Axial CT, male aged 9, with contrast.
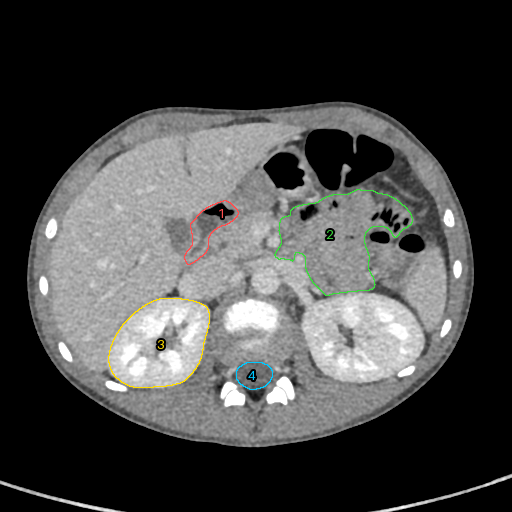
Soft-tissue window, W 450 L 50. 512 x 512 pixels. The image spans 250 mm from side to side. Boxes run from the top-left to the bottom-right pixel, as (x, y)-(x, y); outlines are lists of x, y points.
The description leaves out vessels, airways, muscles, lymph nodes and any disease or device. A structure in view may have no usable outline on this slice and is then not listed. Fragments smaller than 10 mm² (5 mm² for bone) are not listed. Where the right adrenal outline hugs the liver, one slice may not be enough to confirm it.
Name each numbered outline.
1: duodenum
2: small intestine
3: right kidney
4: spinal canal
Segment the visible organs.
Liver: outline (253, 123) (289, 124) (305, 129) (268, 149) (222, 197) (190, 217) (171, 215) (162, 221) (171, 250) (182, 257) (174, 283) (166, 291) (140, 304) (120, 322) (107, 345) (104, 369) (95, 370) (87, 366) (74, 353) (59, 329) (49, 275) (56, 236) (72, 201) (104, 168) (136, 146) (169, 136)
Right kidney: outline (159, 298) (188, 299) (207, 307) (209, 323) (201, 358) (193, 372) (180, 383) (129, 386) (116, 378) (110, 369) (110, 346) (122, 324) (135, 311)
Gallbladder: (165, 217)-(190, 251)
Duodenum: outline (223, 200) (230, 202) (237, 209) (237, 216) (229, 223) (215, 229) (208, 238) (208, 248) (206, 252) (194, 262) (187, 264) (184, 259) (184, 255) (192, 244) (190, 223) (206, 207)
Pancreas: outline (259, 211) (267, 212) (271, 216) (270, 221) (254, 222) (248, 228) (249, 235) (261, 245) (262, 250) (259, 254) (243, 257) (227, 257) (218, 255) (211, 250) (210, 238) (214, 232) (229, 226) (243, 216)
Stomach: outline (279, 148) (296, 151) (307, 165) (311, 180) (308, 193) (300, 199) (280, 196) (268, 209) (259, 209) (240, 215) (236, 205) (228, 199) (228, 194) (259, 160)
Spinal canal: (236, 362)-(272, 389)
Small intestine: outline (356, 189) (373, 190) (395, 198) (410, 212) (412, 222) (396, 237) (383, 226) (373, 226) (365, 233) (368, 268) (375, 284) (372, 289) (325, 295) (310, 279) (301, 253) (296, 252) (292, 261) (275, 257) (281, 243) (279, 222) (295, 206)
Left kidney: outline (347, 293) (376, 294) (402, 303) (412, 313) (424, 335) (419, 356) (401, 370) (369, 382) (343, 381) (326, 374) (308, 347) (302, 318) (315, 302)
Large intestine: outline (324, 127) (350, 130) (389, 143) (395, 153) (393, 166) (387, 173) (381, 173) (364, 185) (352, 189) (325, 191) (317, 188) (302, 151) (302, 144) (309, 130); (366, 228)-(426, 291)
Spleen: (404, 247)-(446, 331)
Bones: (39, 276)-(48, 294); (45, 219)-(56, 238); (58, 342)-(72, 361); (105, 380)-(126, 391); (220, 382)-(245, 406); (225, 299)-(277, 331); (266, 376)-(294, 404); (398, 365)-(414, 376); (440, 319)-(451, 336); (443, 209)-(454, 226); (453, 260)-(461, 277)
Skin surface: outline (331, 101) (368, 106) (401, 123) (441, 165) (463, 210) (473, 256) (471, 300) (459, 338) (433, 376) (398, 405) (369, 421) (325, 437) (264, 447) (193, 441) (160, 433) (110, 411) (75, 387) (58, 370) (40, 341) (32, 320) (27, 287) (28, 255) (36, 221) (54, 186) (72, 163) (121, 122) (156, 108) (259, 109)